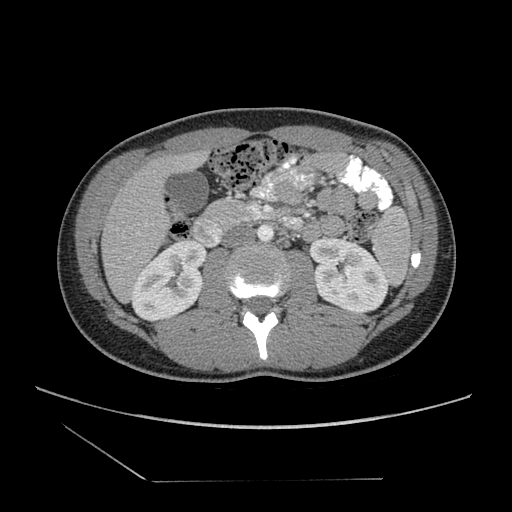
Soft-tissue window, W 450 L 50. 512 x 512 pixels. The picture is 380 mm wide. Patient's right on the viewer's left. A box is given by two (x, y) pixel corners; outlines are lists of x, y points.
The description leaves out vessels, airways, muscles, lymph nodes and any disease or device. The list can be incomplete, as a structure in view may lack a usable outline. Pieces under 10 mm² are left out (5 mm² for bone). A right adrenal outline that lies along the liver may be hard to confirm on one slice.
Axial CT, boy, 15 years old, with intravenous and oral contrast.
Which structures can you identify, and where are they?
Vertebral canal at outline (259, 295) (266, 296) (268, 298) (270, 302) (270, 307) (267, 312) (256, 314) (253, 313) (249, 308) (249, 299) (251, 297). Liver at outline (203, 149) (208, 149) (208, 153) (198, 167) (172, 172) (163, 180) (162, 200) (168, 216) (167, 230) (155, 252) (138, 272) (129, 300) (120, 302) (106, 278) (101, 254) (102, 229) (114, 197) (129, 178) (152, 160) (167, 154). Gallbladder: outline (188, 172) (202, 174) (207, 180) (208, 184) (207, 197) (202, 206) (195, 211) (188, 211) (184, 209) (172, 198) (164, 187) (164, 183) (169, 176) (177, 173). Spleen at outline (393, 206) (402, 208) (407, 217) (410, 229) (408, 266) (405, 276) (399, 285) (392, 285) (389, 282) (376, 258) (372, 244) (372, 235) (381, 217). The pancreas is at outline (223, 197) (238, 198) (245, 202) (247, 205) (245, 214) (239, 220) (226, 225) (214, 219) (204, 211) (209, 203). The duodenum is at outline (200, 216) (205, 216) (214, 220) (222, 230) (218, 241) (213, 246) (206, 246) (192, 235) (194, 222). Small bowel: outline (301, 149) (333, 150) (358, 157) (390, 185) (391, 202) (383, 210) (359, 208) (351, 211) (344, 219) (345, 234) (342, 236) (322, 236) (304, 242) (280, 224) (270, 204) (250, 193) (268, 172). Large bowel at outline (166, 199) (170, 199) (174, 202) (189, 217) (191, 221) (191, 232) (188, 237) (178, 241) (168, 241) (168, 232) (171, 226) (171, 217) (166, 204); outline (259, 138) (279, 140) (293, 146) (295, 150) (290, 157) (267, 170) (259, 181) (248, 189) (243, 191) (226, 189) (220, 182) (220, 176) (212, 172) (207, 165) (209, 154) (217, 148); outline (361, 210) (374, 211) (377, 214) (378, 218) (369, 237) (363, 242) (356, 242) (351, 239) (348, 235) (346, 229) (346, 221) (352, 213). The right kidney is at outline (189, 238) (201, 243) (205, 249) (205, 257) (197, 268) (202, 279) (198, 296) (187, 308) (171, 317) (159, 320) (141, 318) (132, 305) (132, 292) (138, 275) (161, 252). Left kidney: outline (324, 237) (356, 244) (375, 259) (385, 275) (388, 286) (385, 297) (377, 308) (366, 312) (349, 311) (319, 295) (315, 281) (318, 263) (310, 254) (310, 246) (312, 242). The bone is at outline (238, 278) (240, 278) (246, 284) (249, 285) (274, 286) (277, 289) (277, 291) (274, 295) (271, 296) (254, 295) (250, 297) (239, 297) (233, 291) (236, 284) (236, 280); outline (248, 312) (254, 315) (260, 321) (263, 320) (270, 313) (273, 313) (277, 319) (277, 322) (269, 331) (266, 338) (265, 347) (267, 355) (264, 358) (260, 356) (254, 334) (244, 324) (244, 315); (412, 254)-(419, 266). Body surface (skin) at outline (275, 107) (318, 110) (377, 126) (396, 135) (418, 156) (441, 193) (455, 241) (453, 283) (438, 320) (412, 350) (393, 363) (335, 381) (295, 381) (273, 376) (248, 377) (230, 383) (176, 381) (148, 375) (110, 359) (89, 342) (73, 322) (58, 279) (56, 256) (60, 227) (78, 184) (107, 151) (150, 128) (211, 110).